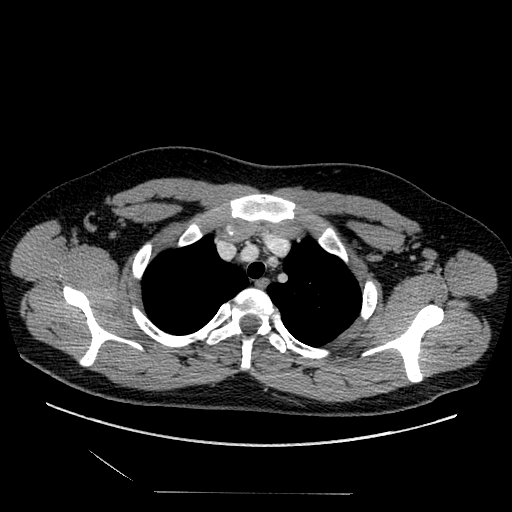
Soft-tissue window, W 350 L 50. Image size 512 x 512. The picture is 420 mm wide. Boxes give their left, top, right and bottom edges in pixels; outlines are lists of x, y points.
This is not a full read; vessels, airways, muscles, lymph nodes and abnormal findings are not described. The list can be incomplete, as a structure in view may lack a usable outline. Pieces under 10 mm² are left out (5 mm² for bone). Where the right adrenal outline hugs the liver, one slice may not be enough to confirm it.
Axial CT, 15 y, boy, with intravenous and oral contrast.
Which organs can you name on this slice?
Spinal canal, right lung, left lung and esophagus.
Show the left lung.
Outline (303, 240) (313, 241) (324, 252) (338, 258) (357, 283) (361, 295) (355, 318) (332, 339) (320, 345) (309, 345) (288, 330) (282, 313) (268, 292) (271, 284) (284, 284) (288, 280) (284, 261) (292, 247).
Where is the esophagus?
At left=253, top=277, right=270, bottom=289.
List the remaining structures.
Spinal canal: left=239, top=315, right=258, bottom=333
Right lung: outline (205, 236) (211, 237) (217, 255) (224, 262) (244, 272) (247, 284) (224, 301) (198, 329) (190, 333) (171, 333) (159, 327) (146, 310) (142, 297) (144, 273) (163, 252) (190, 246)
Skeleton: outline (66, 286) (80, 291) (87, 298) (92, 315) (96, 323) (102, 329) (119, 338) (139, 344) (141, 346) (141, 349) (134, 347) (124, 341) (119, 341) (116, 339) (106, 339) (98, 348) (94, 360) (89, 365) (82, 364) (80, 361) (91, 345) (92, 335) (87, 324) (87, 318) (84, 312) (79, 307) (72, 305) (66, 301) (63, 294) (63, 289); outline (147, 245) (151, 247) (149, 258) (141, 275) (137, 277) (133, 271) (133, 263) (139, 251); outline (248, 289) (261, 291) (271, 303) (272, 312) (266, 315) (270, 328) (266, 333) (258, 333) (258, 329) (262, 324) (261, 317) (257, 313) (248, 311) (238, 320) (239, 333) (234, 333) (217, 342) (209, 343) (207, 341) (214, 330) (223, 327) (232, 320) (230, 314) (203, 338) (192, 336) (190, 338) (192, 341) (185, 345) (169, 346) (146, 333) (137, 323) (133, 314) (133, 309) (137, 309) (155, 327) (168, 335) (188, 336) (203, 328) (216, 315) (222, 305) (229, 304) (231, 311) (236, 306) (235, 299) (237, 296); outline (193, 224) (197, 226) (201, 234) (200, 237) (190, 243) (180, 245) (180, 238) (186, 229); left=230, top=194, right=294, bottom=221; left=242, top=339, right=252, bottom=367; outline (276, 315) (278, 316) (278, 319) (285, 329) (297, 341) (315, 349) (324, 350) (327, 353) (322, 357) (313, 358) (306, 357) (287, 346) (283, 352) (280, 351) (270, 342) (269, 339) (270, 336) (273, 334) (277, 335) (280, 338) (282, 337) (275, 325) (274, 321) (276, 319); outline (328, 228) (338, 236) (340, 243) (345, 251) (347, 257) (346, 260) (339, 255) (328, 251) (321, 245) (319, 239); left=362, top=282, right=376, bottom=318; outline (429, 305) (440, 308) (443, 312) (443, 318) (438, 324) (427, 329) (420, 338) (420, 350) (417, 361) (422, 375) (421, 379) (418, 381) (412, 381) (408, 378) (403, 357) (396, 348) (386, 348) (363, 355) (368, 350) (382, 346) (398, 338) (408, 329) (418, 312)
Outer skin contour: outline (164, 146) (202, 148) (257, 164) (341, 162) (370, 166) (407, 180) (481, 222) (510, 250) (511, 271) (510, 290) (499, 332) (479, 378) (472, 385) (426, 405) (397, 413) (304, 417) (259, 411) (141, 407) (117, 403) (72, 389) (32, 367) (18, 349) (2, 295) (1, 236) (49, 190) (129, 154)